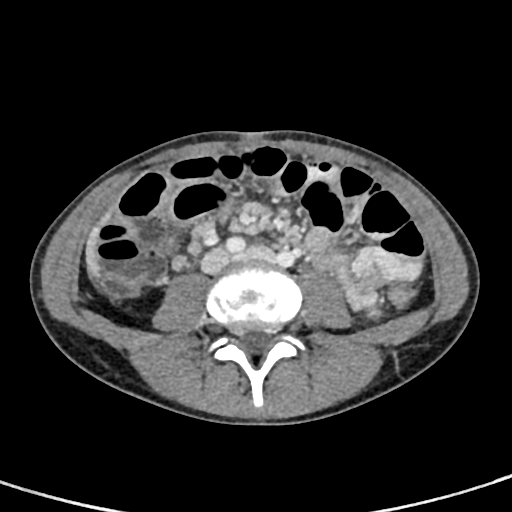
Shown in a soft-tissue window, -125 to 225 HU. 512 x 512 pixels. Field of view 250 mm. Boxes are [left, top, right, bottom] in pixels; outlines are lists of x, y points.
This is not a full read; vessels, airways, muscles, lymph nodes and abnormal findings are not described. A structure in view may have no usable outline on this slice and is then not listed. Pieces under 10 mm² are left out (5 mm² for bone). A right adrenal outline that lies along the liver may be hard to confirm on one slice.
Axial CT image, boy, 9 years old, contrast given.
Structures:
- Liver: outline 112,205 113,217 103,223 99,227 97,232 95,254 99,265 100,273 97,276 93,276 90,274 86,260 86,244 92,230
- Large bowel: outline 108,222 122,225 141,245 156,250 166,260 168,267 166,273 159,277 149,289 133,297 106,295 98,290 93,282 93,279 103,273 98,255 98,237 100,230; outline 402,282 414,283 417,287 417,292 409,304 397,309 388,300 386,289 392,284
- Small bowel: outline 264,145 278,147 296,160 338,162 357,167 389,189 413,218 426,250 419,277 389,283 380,294 380,315 377,318 370,319 355,312 337,276 315,267 304,246 304,236 310,224 301,206 300,192 273,197 254,180 222,179 221,182 237,200 237,210 223,222 205,219 191,224 172,252 146,245 126,225 116,221 119,195 142,172 189,157 242,153 with a hole 354,222 361,232 380,243 362,246 355,252 342,251 338,244 339,232 344,225
- Bone: outline 246,270 278,272 289,278 301,294 301,302 295,314 284,321 264,321 251,313 245,319 235,320 229,317 225,322 216,319 207,308 212,289 223,278; [212, 338, 226, 347]; outline 287,336 298,340 303,347 301,348 293,344 292,345 295,348 295,353 293,355 281,357 273,363 262,381 262,403 258,406 255,405 252,394 252,385 245,370 236,361 232,359 218,359 215,354 220,348 231,344 243,352 249,365 254,370 259,370 266,360 268,353 276,344 283,341 288,343 291,342 285,338
- Body surface (skin): outline 282,130 330,136 386,158 421,183 454,218 473,249 479,272 475,307 454,344 426,370 384,395 336,415 286,425 235,425 189,417 115,389 67,358 45,332 30,292 30,268 35,250 60,212 109,169 169,140 211,131